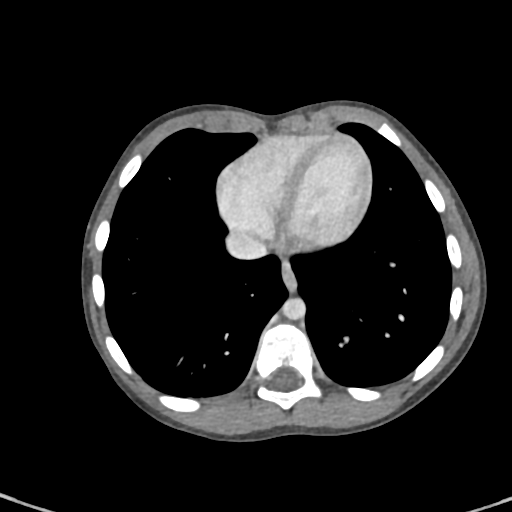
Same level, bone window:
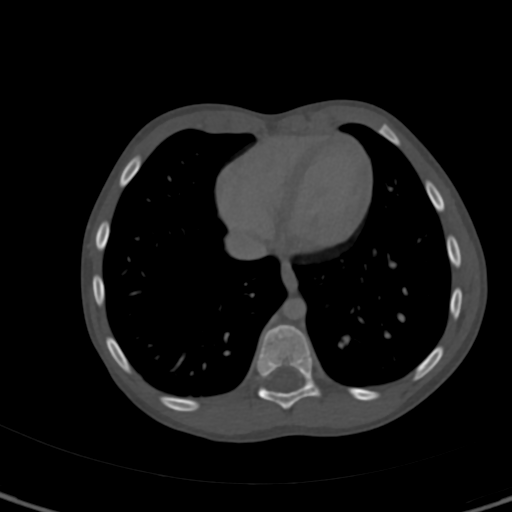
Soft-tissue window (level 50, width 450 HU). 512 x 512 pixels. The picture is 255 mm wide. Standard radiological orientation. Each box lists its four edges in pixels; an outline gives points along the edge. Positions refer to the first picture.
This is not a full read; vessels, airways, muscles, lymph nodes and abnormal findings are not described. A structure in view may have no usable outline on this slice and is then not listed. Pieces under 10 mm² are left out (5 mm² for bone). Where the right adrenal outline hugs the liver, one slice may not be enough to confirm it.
Axial CT, 5 y, boy, with contrast.
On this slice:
Right lung: outline (188, 128) (210, 134) (254, 136) (254, 143) (225, 164) (215, 178) (213, 193) (217, 215) (227, 229) (223, 246) (237, 260) (274, 256) (279, 261) (281, 281) (287, 291) (283, 302) (263, 326) (241, 382) (230, 391) (198, 397) (161, 391) (145, 381) (131, 365) (108, 323) (102, 277) (102, 259) (110, 237) (110, 224) (122, 191) (161, 142)
Heart: outline (331, 133) (343, 133) (354, 139) (362, 148) (370, 168) (369, 200) (353, 231) (335, 243) (313, 249) (296, 252) (273, 250) (252, 259) (235, 256) (227, 244) (231, 230) (218, 208) (217, 181) (221, 172) (269, 136)
Vertebral canal: left=272, top=369, right=299, bottom=390
Esophagus: left=282, top=262, right=295, bottom=290
Left lung: outline (343, 124) (362, 124) (370, 128) (396, 146) (409, 161) (439, 217) (451, 269) (447, 322) (435, 346) (402, 377) (363, 387) (343, 385) (322, 367) (306, 328) (308, 308) (298, 290) (298, 279) (292, 268) (295, 256) (318, 254) (348, 241) (368, 213) (374, 185) (372, 162) (363, 145) (353, 135) (340, 130) with a hole (343, 335) (348, 335) (350, 341) (339, 348) (337, 343)
Bone: left=92, top=275, right=103, bottom=305; left=95, top=221, right=109, bottom=250; left=106, top=337, right=130, bottom=373; left=119, top=156, right=140, bottom=186; left=160, top=396, right=199, bottom=411; outline (280, 324) (291, 325) (305, 336) (312, 358) (311, 377) (320, 392) (318, 396) (302, 397) (288, 408) (283, 408) (274, 401) (266, 400) (258, 395) (258, 390) (261, 387) (270, 391) (287, 393) (297, 390) (305, 383) (305, 378) (293, 366) (285, 363) (265, 377) (262, 377) (258, 371) (256, 360) (262, 337) (269, 329); left=348, top=388, right=379, bottom=401; left=378, top=124, right=400, bottom=145; outline (438, 346) (441, 346) (443, 349) (443, 353) (439, 361) (426, 374) (415, 380) (413, 378) (418, 366); left=426, top=180, right=444, bottom=211; left=447, top=235, right=461, bottom=267; left=450, top=288, right=462, bottom=319
Body surface (skin): outline (337, 100) (368, 104) (397, 120) (435, 160) (457, 192) (477, 235) (486, 273) (483, 313) (469, 349) (447, 378) (423, 400) (394, 419) (364, 431) (343, 435) (287, 435) (237, 442) (202, 437) (162, 423) (134, 403) (113, 378) (93, 342) (84, 312) (84, 238) (92, 212) (112, 171) (142, 129) (157, 118) (181, 108) (218, 104) (274, 114)